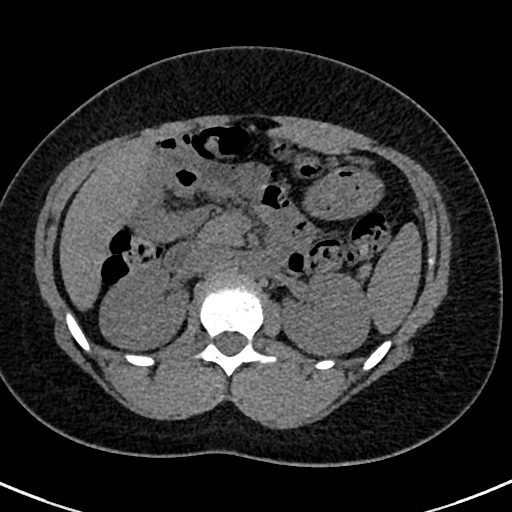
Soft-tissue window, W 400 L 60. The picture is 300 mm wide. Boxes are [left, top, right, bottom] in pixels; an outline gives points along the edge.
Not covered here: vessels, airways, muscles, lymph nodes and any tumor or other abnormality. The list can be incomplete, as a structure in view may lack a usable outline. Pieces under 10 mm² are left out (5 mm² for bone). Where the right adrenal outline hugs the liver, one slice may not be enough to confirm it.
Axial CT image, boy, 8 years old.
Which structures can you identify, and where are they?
| Organ or tissue | Where |
|---|---|
| Spinal canal | [214, 331, 246, 355] |
| Liver | outline 139,142 149,144 139,181 101,256 96,292 88,309 84,310 71,297 62,276 60,244 65,217 99,163 114,152; outline 281,126 286,126 322,136 341,144 347,149 347,151 342,151 338,153 324,151 275,134 274,130 |
| Spleen | outline 411,221 415,224 421,241 417,289 400,325 391,333 383,333 378,330 374,321 368,285 382,254 399,231 |
| Stomach | outline 340,168 355,168 371,172 381,184 381,198 373,208 358,215 339,219 318,218 306,209 303,196 313,183 329,172 |
| Pancreas | [198, 212, 250, 247]; [356, 262, 371, 283] |
| Duodenum | outline 183,241 199,241 231,249 247,250 249,254 246,256 217,255 196,250 192,251 187,256 180,269 177,271 170,271 165,266 166,253 171,245 |
| Small intestine | outline 182,131 189,133 190,147 205,161 259,161 266,164 271,177 286,187 290,199 318,229 319,235 306,247 290,251 281,261 263,243 264,223 245,206 237,210 216,208 195,231 168,242 154,239 126,224 153,142 159,137 |
| Large intestine | outline 124,227 132,228 162,245 161,263 157,266 142,265 133,267 113,284 104,285 100,280 100,271 104,255 108,250 113,236 120,228; [191, 123, 253, 159]; outline 273,140 280,140 285,142 300,152 306,152 316,155 323,162 323,169 317,175 311,178 301,178 296,176 292,172 291,166 288,163 275,157 270,153 268,149 268,144; outline 377,211 384,213 389,218 392,233 386,245 375,256 356,260 339,269 304,275 293,275 286,271 285,263 291,253 306,250 320,238 346,233 356,220 |
| Right kidney | outline 139,268 159,269 171,281 185,288 187,306 180,328 169,341 154,349 133,351 112,344 102,335 99,309 106,294 128,273 |
| Left kidney | outline 324,272 344,274 356,281 365,294 370,310 365,340 354,350 340,355 317,355 305,351 288,337 283,328 283,299 304,299 310,292 312,276 |
| Skeleton | outline 68,316 72,317 81,331 87,342 87,348 84,348 76,340 70,331 67,321; [128, 356, 152, 365]; outline 233,289 244,290 259,301 262,320 252,336 251,346 256,353 272,357 273,360 244,361 229,374 218,363 195,356 210,345 226,356 234,356 248,343 248,339 237,330 224,330 211,335 200,317 202,305 209,295; [317, 360, 332, 369]; [365, 342, 389, 368] |
| Outer skin contour | outline 223,46 273,46 301,50 339,60 384,80 419,104 448,133 470,163 485,192 497,229 502,265 503,315 497,357 487,382 473,403 445,430 413,449 378,461 338,467 282,465 217,453 182,457 123,455 82,445 53,431 1,384 1,192 42,139 104,87 163,58 |